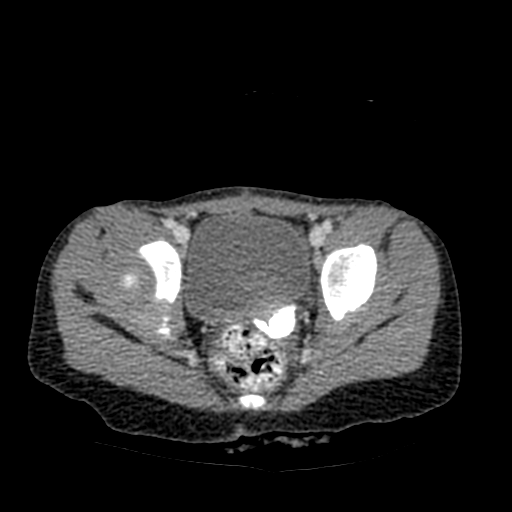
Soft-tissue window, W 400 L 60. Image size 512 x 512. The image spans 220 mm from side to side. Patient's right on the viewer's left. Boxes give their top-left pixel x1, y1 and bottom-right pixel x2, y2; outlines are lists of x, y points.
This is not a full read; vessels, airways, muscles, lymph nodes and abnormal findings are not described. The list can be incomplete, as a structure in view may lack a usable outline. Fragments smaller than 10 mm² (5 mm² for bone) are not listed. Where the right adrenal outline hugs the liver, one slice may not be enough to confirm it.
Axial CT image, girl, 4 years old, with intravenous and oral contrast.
Anatomy:
The right femoral head is at x1=120 y1=272 x2=137 y2=286. Urinary bladder: outline [216, 215, 265, 217, 289, 225, 308, 258, 309, 282, 305, 291, 291, 302, 231, 321, 215, 323, 193, 316, 185, 302, 190, 242, 198, 225]. The rectum is at outline [232, 323, 252, 324, 278, 344, 287, 361, 287, 374, 278, 389, 263, 393, 241, 392, 226, 389, 217, 381, 207, 362, 208, 343, 217, 330]. The small intestine is at x1=251 y1=303 x2=298 y2=338. Other bones: outline [159, 240, 162, 240, 169, 245, 171, 250, 179, 259, 180, 263, 181, 276, 179, 290, 171, 302, 165, 298, 158, 299, 155, 296, 157, 283, 155, 273, 139, 251, 143, 245]; x1=240 y1=395 x2=264 y2=407; outline [360, 244, 369, 246, 376, 259, 376, 271, 372, 275, 368, 297, 359, 307, 353, 311, 347, 311, 341, 319, 336, 320, 324, 301, 321, 286, 322, 268, 327, 257, 334, 251]. The outer skin contour is at outline [228, 186, 376, 200, 397, 207, 426, 224, 447, 251, 459, 297, 461, 370, 451, 396, 419, 415, 355, 426, 318, 443, 265, 444, 228, 449, 123, 433, 108, 425, 86, 405, 41, 381, 28, 360, 28, 339, 38, 275, 59, 233, 80, 214, 105, 204, 172, 198].